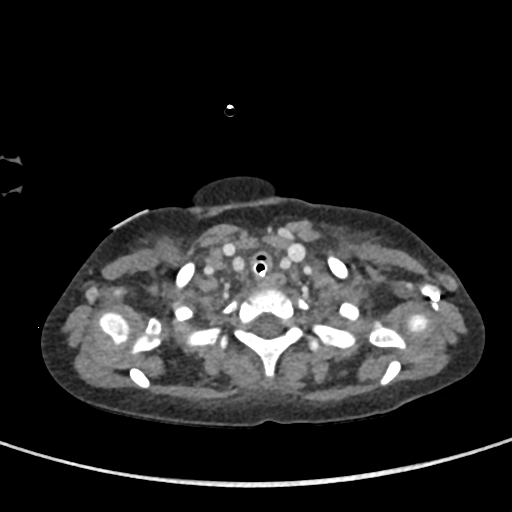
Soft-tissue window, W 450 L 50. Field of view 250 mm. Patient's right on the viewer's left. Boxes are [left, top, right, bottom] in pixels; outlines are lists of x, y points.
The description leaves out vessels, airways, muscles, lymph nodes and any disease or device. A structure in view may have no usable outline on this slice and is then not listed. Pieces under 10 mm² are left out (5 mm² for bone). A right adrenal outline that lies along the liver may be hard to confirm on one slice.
Pediatric CT, axial slice, 2 y, boy, contrast given.
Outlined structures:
Spinal canal: [253, 314, 282, 338]
Esophagus: [259, 272, 284, 285]
Bones: [100, 313, 127, 343]; [130, 368, 148, 387]; [133, 336, 159, 352]; [146, 318, 160, 334]; [175, 306, 192, 321]; [176, 263, 194, 287]; [189, 328, 219, 345]; [224, 302, 236, 313]; outline 292,327 298,328 301,331 301,335 278,355 273,366 272,375 266,374 264,362 261,356 241,341 235,334 237,330 241,330 246,333 252,333 265,340 269,340 285,335; [239, 290, 292, 322]; [314, 325, 354, 347]; [328, 257, 347, 277]; [340, 303, 358, 320]; [370, 324, 405, 348]; [381, 361, 400, 384]; [410, 316, 425, 330]
Skin surface: outline 230,176 258,178 283,197 376,212 416,234 455,273 481,317 483,347 475,366 458,381 386,415 331,425 271,423 243,429 175,425 103,411 73,397 46,366 42,354 42,331 50,311 74,275 102,239 123,220 154,208 186,207 207,184